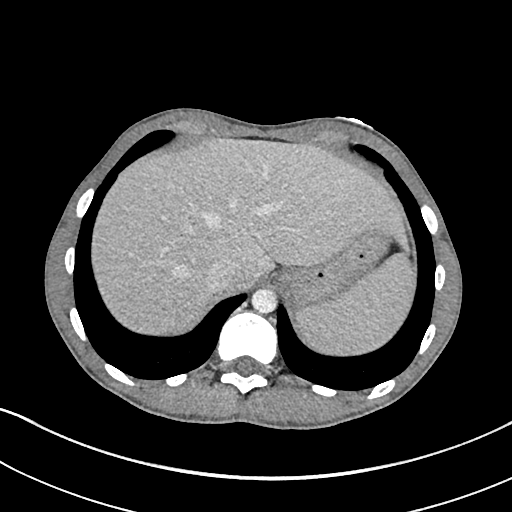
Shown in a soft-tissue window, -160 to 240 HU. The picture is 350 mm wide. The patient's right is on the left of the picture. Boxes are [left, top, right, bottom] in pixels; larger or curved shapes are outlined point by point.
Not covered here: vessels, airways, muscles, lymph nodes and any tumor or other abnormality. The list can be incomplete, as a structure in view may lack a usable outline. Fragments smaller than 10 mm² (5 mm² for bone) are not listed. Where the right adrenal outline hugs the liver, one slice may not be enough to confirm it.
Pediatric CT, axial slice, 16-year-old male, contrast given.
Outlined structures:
The right lung is at outline 159,130 169,131 172,135 117,173 93,220 89,263 105,309 122,328 134,334 176,338 191,332 223,300 240,295 244,298 223,322 215,346 201,364 176,375 146,379 119,369 94,348 76,306 74,264 82,219 99,186 137,142. Liver at outline 212,138 315,146 364,170 384,187 397,207 410,253 385,231 363,231 322,262 300,265 278,261 260,277 213,295 180,333 160,335 130,329 108,308 94,272 92,242 102,203 118,176 137,160 161,151 182,150. The spinal canal is at [233, 355, 257, 376]. The stomach is at outline 368,232 385,234 390,242 389,250 371,270 324,299 293,304 283,289 271,278 271,275 282,267 312,267 323,264 353,239. Left lung at outline 358,146 369,148 385,159 419,207 431,237 435,261 433,303 419,347 402,371 370,387 337,389 305,379 287,365 278,345 279,308 284,309 296,337 309,350 338,358 362,356 383,347 396,335 410,313 418,286 418,252 404,206 386,178 384,169 358,151. Spleen at outline 398,252 405,254 411,264 413,294 403,321 386,342 363,353 338,355 320,352 302,337 296,319 298,308 321,303 340,294. Skeleton: [65, 248, 73, 273]; outline 73,308 76,310 81,322 85,337 84,339 82,339 78,335 72,325 70,319 70,311; outline 89,189 93,191 91,200 84,213 81,216 79,216 76,211 78,201 82,195; outline 106,364 122,372 133,384 130,385 114,378 106,370; [166, 374, 186, 386]; [218, 312, 276, 363]; outline 232,372 235,372 245,378 253,374 256,374 261,376 267,383 264,386 255,386 243,393 232,383 226,383 221,380 223,374; [312, 385, 335, 396]; outline 389,380 393,380 394,385 387,393 378,397 368,397 377,385 387,382; outline 430,325 434,326 435,332 429,345 424,351 420,353 422,340; [422, 206, 437, 233]; [435, 265, 445, 289]. The outer skin contour is at outline 175,108 207,110 254,124 352,118 382,134 407,158 435,202 451,240 461,273 461,302 455,327 444,348 402,396 366,415 314,429 278,429 241,421 193,423 169,419 136,407 99,384 78,363 56,328 46,301 44,269 50,242 73,193 116,140 135,123.